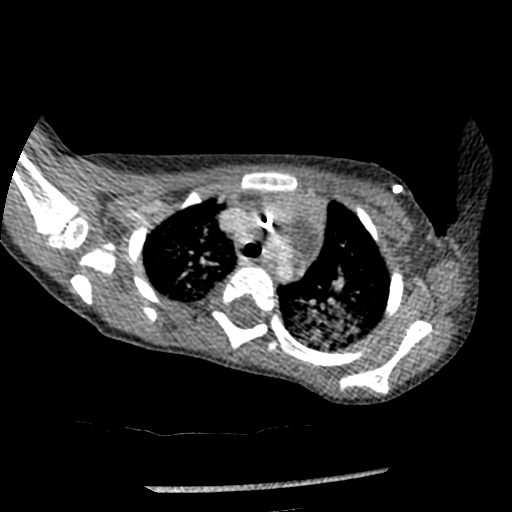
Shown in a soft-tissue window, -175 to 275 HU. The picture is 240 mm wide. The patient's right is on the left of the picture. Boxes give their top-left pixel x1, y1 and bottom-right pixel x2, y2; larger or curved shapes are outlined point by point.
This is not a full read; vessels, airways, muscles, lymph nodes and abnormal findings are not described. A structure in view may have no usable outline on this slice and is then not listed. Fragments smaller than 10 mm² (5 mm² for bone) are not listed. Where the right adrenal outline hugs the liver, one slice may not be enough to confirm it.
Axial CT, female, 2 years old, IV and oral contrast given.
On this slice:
[{"structure": "right lung", "location": ["outline [209, 197, 215, 197, 224, 204, 221, 213, 223, 228, 240, 243, 259, 243, 261, 251, 257, 257, 243, 258, 206, 299, 194, 305, 179, 304, 159, 295, 149, 283, 142, 265, 142, 248, 146, 236, 157, 223, 174, 211]"]},
{"structure": "spinal canal", "location": ["x1=228 y1=296 x2=260 y2=327"]},
{"structure": "esophagus", "location": ["outline [266, 252, 274, 253, 277, 259, 278, 266, 276, 270, 273, 272, 269, 272, 257, 266, 241, 266, 238, 262, 240, 259, 260, 258]"]},
{"structure": "thymus", "location": ["x1=266 y1=194 x2=327 y2=216"]},
{"structure": "left lung", "location": ["outline [331, 200, 341, 202, 355, 213, 377, 243, 390, 274, 387, 304, 381, 321, 361, 339, 335, 349, 312, 347, 293, 336, 282, 321, 276, 294, 280, 284, 302, 275, 316, 255, 322, 240, 326, 207]"]},
{"structure": "skeleton", "location": ["outline [22, 153, 50, 185, 78, 208, 70, 219, 74, 220, 80, 217, 87, 223, 87, 233, 77, 247, 73, 249, 65, 246, 54, 247, 48, 243, 51, 234, 44, 234, 37, 230, 34, 216, 13, 177, 18, 169]", "x1=71 y1=274 x2=91 y2=303", "x1=80 y1=249 x2=115 y2=273", "x1=106 y1=245 x2=113 y2=249", "x1=126 y1=226 x2=146 y2=261", "x1=135 y1=276 x2=157 y2=301", "x1=144 y1=307 x2=156 y2=320", "x1=182 y1=192 x2=200 y2=206", "outline [215, 311, 225, 315, 236, 327, 240, 329, 252, 329, 258, 324, 264, 324, 266, 326, 266, 331, 259, 336, 245, 341, 236, 347, 233, 347, 224, 329, 213, 316, 213, 313]", "outline [249, 266, 262, 269, 271, 280, 273, 295, 270, 297, 274, 301, 274, 304, 269, 310, 266, 311, 257, 305, 251, 293, 244, 293, 227, 302, 223, 298, 224, 290, 227, 285, 231, 283, 230, 280, 232, 277, 240, 269]", "x1=242 y1=172 x2=297 y2=190", "x1=269 y1=343 x2=275 y2=349", "outline [275, 315, 283, 328, 297, 342, 307, 348, 329, 354, 350, 353, 357, 354, 357, 356, 351, 361, 335, 365, 315, 365, 311, 362, 299, 359, 286, 352, 282, 348, 272, 328, 271, 321]", "outline [417, 321, 427, 322, 431, 326, 431, 331, 410, 348, 413, 351, 407, 351, 396, 362, 387, 377, 388, 389, 385, 393, 376, 391, 367, 385, 347, 385, 341, 388, 340, 382, 343, 378, 375, 370, 387, 363, 399, 349, 399, 346, 410, 325]", "x1=357 y1=208 x2=377 y2=238", "x1=388 y1=274 x2=402 y2=312"]},
{"structure": "outer skin contour", "location": ["outline [466, 115, 482, 138, 493, 167, 493, 185, 481, 240, 479, 291, 473, 323, 458, 351, 442, 368, 416, 387, 381, 403, 336, 403, 287, 381, 192, 357, 153, 351, 111, 338, 52, 296, 0, 244, 1, 208, 20, 156, 42, 117, 68, 146, 84, 153, 291, 153, 369, 162, 397, 176, 425, 213, 432, 220, 441, 222, 452, 208, 455, 146]"]}]